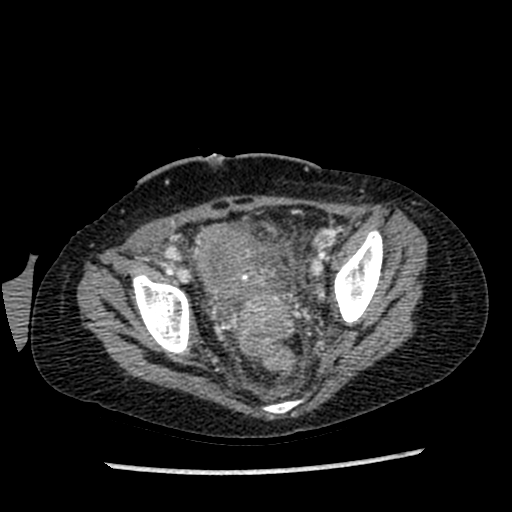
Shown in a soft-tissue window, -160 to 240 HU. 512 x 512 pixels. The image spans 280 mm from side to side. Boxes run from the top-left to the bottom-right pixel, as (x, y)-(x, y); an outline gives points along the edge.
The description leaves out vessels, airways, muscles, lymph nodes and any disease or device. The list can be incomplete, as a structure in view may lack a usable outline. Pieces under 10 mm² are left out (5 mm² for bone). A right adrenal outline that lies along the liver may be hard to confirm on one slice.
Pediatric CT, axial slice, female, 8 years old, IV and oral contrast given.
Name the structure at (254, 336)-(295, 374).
Rectum.
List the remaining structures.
Urinary bladder: (199, 231)-(244, 288)
Bones: outline (140, 275) (144, 275) (154, 283) (177, 288) (187, 300) (188, 338) (182, 351) (174, 352) (166, 349) (148, 330) (135, 297) (134, 279); (265, 401)-(298, 412); outline (373, 231) (378, 233) (382, 244) (378, 282) (363, 313) (356, 320) (347, 322) (342, 317) (336, 299) (335, 279) (344, 265) (362, 246) (368, 234)
Skin surface: outline (245, 153) (281, 154) (327, 168) (386, 178) (410, 188) (443, 212) (473, 248) (487, 286) (487, 320) (472, 352) (442, 380) (389, 405) (336, 425) (268, 439) (223, 439) (185, 433) (74, 399) (52, 387) (15, 338) (1, 298) (1, 288) (26, 270) (42, 270) (48, 266) (79, 230) (156, 168) (192, 156)